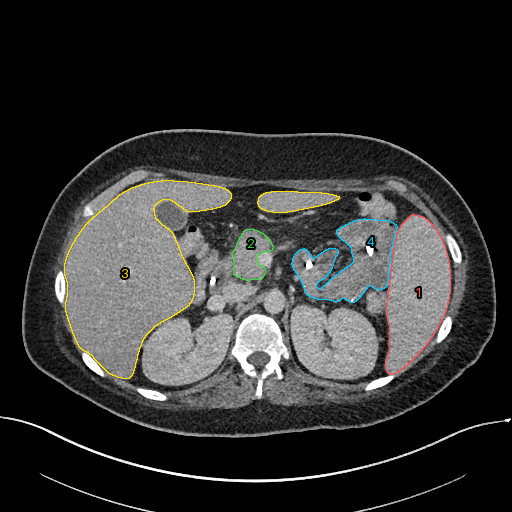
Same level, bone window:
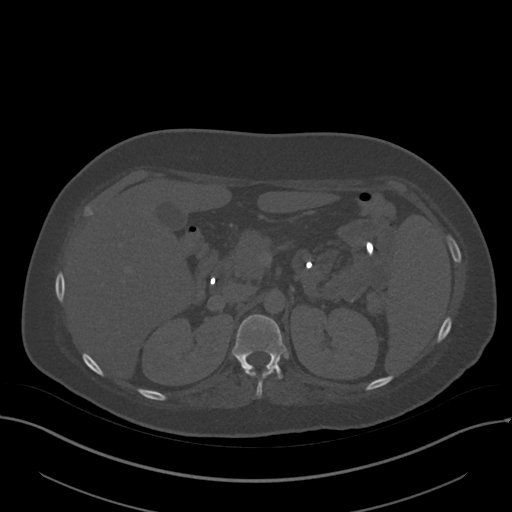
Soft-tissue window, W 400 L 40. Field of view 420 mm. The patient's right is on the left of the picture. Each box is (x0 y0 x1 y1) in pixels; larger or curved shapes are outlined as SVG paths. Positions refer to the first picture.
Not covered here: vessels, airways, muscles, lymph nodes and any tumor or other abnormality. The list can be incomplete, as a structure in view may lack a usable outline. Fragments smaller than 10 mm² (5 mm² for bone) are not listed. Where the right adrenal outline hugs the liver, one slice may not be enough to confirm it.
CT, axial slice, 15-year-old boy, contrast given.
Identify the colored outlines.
1: spleen
2: pancreas
3: liver
4: small bowel
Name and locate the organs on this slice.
[{"structure": "liver", "location": ["outline M161 180L219 186L227 189L231 198L225 205L199 211H186L169 199H163L154 206L155 217L173 233L193 276L194 294L189 305L156 325L145 336L132 375L121 378L108 373L78 346L74 338L65 311L67 282L64 263L76 236L93 216L122 192Z", "outline M271 191L321 192L336 195L339 196V198L329 203L318 206L287 212H273L260 208L257 203L258 197L261 194Z"]},
{"structure": "right kidney", "location": ["outline M221 313L231 316L232 329L225 356L215 370L198 381L184 385L156 383L145 375L142 369V350L149 337L159 327L172 319L183 318L189 323L194 336L197 327Z"]},
{"structure": "gallbladder", "location": ["outline M164 201L173 203L185 212L186 223L182 228L178 230L171 229L157 217L156 207L158 204Z"]},
{"structure": "large bowel", "location": ["outline M189 224L196 225L204 236L207 244L219 252L218 261L207 274L205 286L206 297L204 302L200 305L193 304L197 289L195 271L199 261L195 255L186 257L178 240L186 231V228Z", "outline M362 191L379 192L394 205L396 210L395 217L393 219H389L373 218L361 215L360 206L356 201V196Z", "outline M386 289L387 292L383 312L377 316L372 315L367 310V293L370 291H382Z"]},
{"structure": "duodenum", "location": ["outline M228 253L230 254L232 259L231 274L225 283L223 289L219 293L212 294L208 291L210 276L217 264Z"]},
{"structure": "pancreas", "location": ["outline M246 229H254L263 233L273 246L272 250L261 252L257 256V262L265 268V273L261 279L246 280L233 274L234 264L231 253L235 248L239 237Z"]},
{"structure": "vertebral canal", "location": ["outline M258 351L264 352L269 356V360L261 367H257L254 364L247 361L249 355Z"]},
{"structure": "small bowel", "location": ["outline M364 218L389 220L397 226L391 248L387 285L382 289L368 286L354 302L344 298L333 301L307 295L291 264L294 254L304 248L313 258L328 248L338 250L330 272L316 285L320 288L353 261L351 248L337 235L336 230L349 222Z"]},
{"structure": "left kidney", "location": ["outline M300 304L314 306L326 316L335 308H346L363 315L372 325L378 340V354L371 372L349 380L321 377L310 372L296 354L291 332V315Z"]},
{"structure": "left adrenal", "location": ["(306 298 315 302)"]},
{"structure": "spleen", "location": ["outline M412 214L427 219L443 241L450 269V293L443 318L426 345L406 366L389 374L385 366L389 350L386 306L392 254L398 229Z"]},
{"structure": "bone", "location": ["outline M60 272L63 276L65 285L64 294L61 301L56 295L55 289L56 278Z", "outline M84 353H86L99 366L103 373L102 375L95 372L85 363L82 357Z", "outline M139 389L153 390L159 392L164 395L165 398L151 399L141 394L138 391Z", "outline M254 314L272 319L279 328L282 343L287 352V357H285L283 353L280 354L277 363L281 375L279 378L275 370L262 377V374L267 370L266 365L270 361V355L266 351H253L245 359L253 367L250 370L255 372V375L247 374L232 353L240 325L246 318Z", "(256 380 262 395)", "outline M388 376H392V378L387 383L372 389H366V387L374 380Z", "outline M448 317L451 321L449 331L441 340L438 341L437 338L440 327L444 320Z", "outline M448 236L453 239L459 249L461 258L458 262L455 261L452 256L448 244Z"]},
{"structure": "body surface (skin)", "location": ["outline M177 128L254 134H356L384 140L424 160L446 178L465 201L489 253L495 282V323L480 355L432 398L390 419L364 427L310 429L256 437H196L151 429L113 415L41 371L24 346L22 304L32 255L52 205L64 187L105 150L135 136Z"]}]